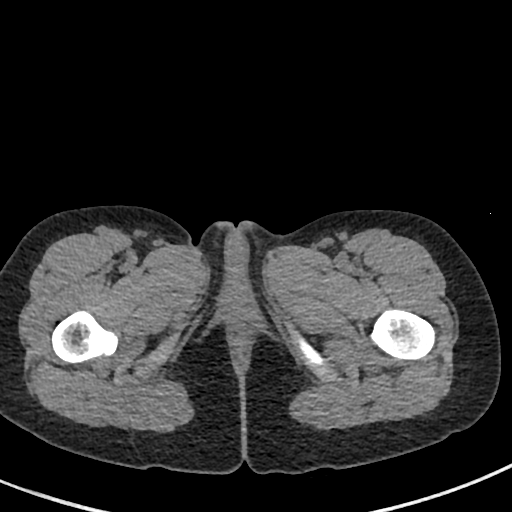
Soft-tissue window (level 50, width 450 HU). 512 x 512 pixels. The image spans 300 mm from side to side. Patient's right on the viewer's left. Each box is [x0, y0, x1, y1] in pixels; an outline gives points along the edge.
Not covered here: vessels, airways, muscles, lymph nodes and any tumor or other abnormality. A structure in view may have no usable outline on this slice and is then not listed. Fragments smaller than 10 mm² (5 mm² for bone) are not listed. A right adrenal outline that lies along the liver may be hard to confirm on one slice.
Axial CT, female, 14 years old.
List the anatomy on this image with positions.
| Label | Position |
|---|---|
| Upper right femur | outline 80,310 88,312 105,330 113,332 117,336 117,346 112,354 104,354 76,363 66,362 57,356 51,344 52,331 63,319 |
| Upper left femur | outline 387,309 409,312 432,326 434,342 427,353 416,359 403,359 388,354 372,340 370,332 378,318 |
| Remaining bones | [300, 340, 322, 364] |
| Body surface (skin) | outline 107,205 154,210 193,234 218,222 253,222 274,232 289,232 328,214 349,210 396,210 431,220 444,229 471,260 493,306 499,332 501,366 497,390 490,405 467,428 418,451 360,467 300,474 261,474 245,468 222,474 133,469 75,455 42,441 1,419 0,415 1,264 24,236 49,216 76,208 |